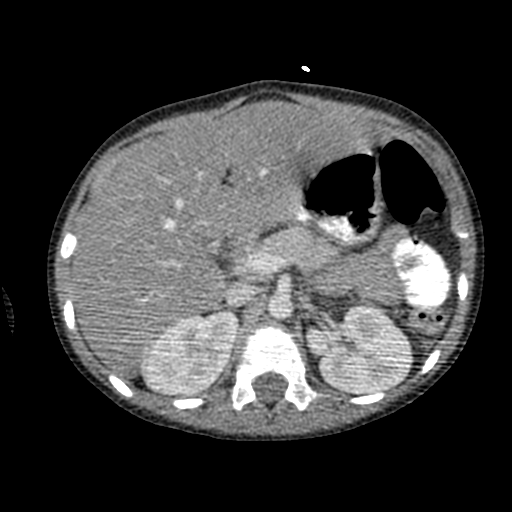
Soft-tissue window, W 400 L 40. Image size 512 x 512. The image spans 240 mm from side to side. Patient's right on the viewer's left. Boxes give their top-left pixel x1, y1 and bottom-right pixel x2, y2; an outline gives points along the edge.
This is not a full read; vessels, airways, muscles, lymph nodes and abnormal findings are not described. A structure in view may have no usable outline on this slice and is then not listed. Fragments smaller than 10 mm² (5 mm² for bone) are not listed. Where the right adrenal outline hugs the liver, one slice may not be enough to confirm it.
Axial CT, 5 y, male, IV and oral contrast given.
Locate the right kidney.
Outline [221, 310, 229, 310, 236, 315, 237, 328, 231, 353, 218, 378, 207, 389, 190, 395, 167, 395, 150, 388, 145, 379, 146, 363, 150, 348, 160, 334, 187, 316, 205, 317].
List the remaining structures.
- Vertebral canal: outline [264, 374, 277, 374, 282, 378, 284, 382, 284, 388, 281, 395, 273, 400, 265, 400, 258, 397, 252, 389, 252, 384, 254, 380, 257, 377]
- Liver: outline [261, 101, 294, 102, 359, 116, 389, 135, 369, 149, 341, 153, 313, 168, 289, 207, 268, 227, 247, 255, 243, 274, 230, 297, 205, 313, 186, 315, 167, 326, 153, 342, 141, 376, 128, 377, 113, 371, 86, 342, 78, 325, 73, 300, 72, 265, 76, 242, 94, 197, 114, 168, 146, 144, 185, 126]
- Stomach: outline [351, 153, 374, 153, 376, 156, 383, 222, 368, 244, 349, 250, 305, 223, 300, 215, 300, 207, 304, 187, 314, 173, 329, 162]
- Pancreas: outline [295, 227, 307, 228, 328, 241, 337, 251, 335, 257, 309, 275, 295, 265, 270, 275, 255, 275, 250, 269, 249, 262, 261, 240, 273, 232]
- Small bowel: outline [389, 226, 407, 229, 444, 260, 450, 278, 447, 295, 440, 303, 384, 307, 346, 300, 323, 300, 314, 292, 313, 279, 319, 272, 342, 254, 368, 247]
- Large bowel: outline [393, 139, 403, 140, 415, 147, 441, 182, 447, 198, 450, 230, 460, 247, 460, 265, 456, 269, 428, 242, 388, 215, 378, 154, 381, 147]; outline [423, 307, 439, 308, 446, 316, 445, 328, 426, 347, 423, 347, 416, 342, 410, 336, 407, 329, 407, 322, 410, 314, 413, 311]
- Left kidney: outline [357, 305, 373, 306, 383, 313, 405, 335, 413, 354, 413, 362, 406, 375, 394, 386, 378, 393, 336, 389, 321, 375, 318, 370, 320, 361, 310, 354, 304, 341, 304, 328, 308, 324, 345, 322, 351, 308]
- Bone: x1=61 y1=234 x2=76 y2=257; x1=64 y1=300 x2=74 y2=328; x1=110 y1=376 x2=132 y2=396; x1=174 y1=398 x2=202 y2=408; outline [268, 327, 288, 334, 297, 349, 304, 368, 305, 382, 316, 394, 303, 409, 299, 409, 293, 402, 286, 399, 285, 392, 289, 383, 287, 378, 272, 369, 252, 379, 251, 386, 255, 394, 253, 400, 245, 403, 240, 409, 233, 406, 232, 394, 236, 384, 236, 373, 244, 363, 248, 339, 257, 330]; x1=352 y1=393 x2=383 y2=404; x1=422 y1=350 x2=439 y2=372; x1=458 y1=275 x2=467 y2=299
- Body surface (skin): outline [260, 80, 309, 82, 352, 89, 394, 101, 422, 117, 444, 138, 461, 165, 473, 191, 483, 230, 484, 271, 479, 307, 469, 336, 452, 365, 425, 392, 396, 411, 353, 429, 313, 438, 280, 441, 220, 439, 161, 426, 130, 413, 96, 388, 73, 364, 56, 332, 48, 300, 47, 256, 56, 217, 77, 176, 100, 145, 119, 128, 150, 110]